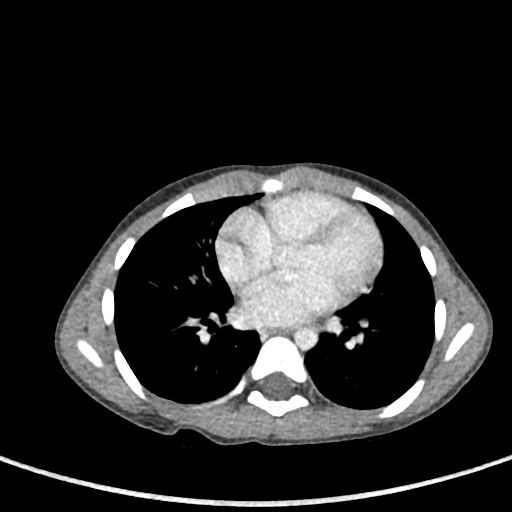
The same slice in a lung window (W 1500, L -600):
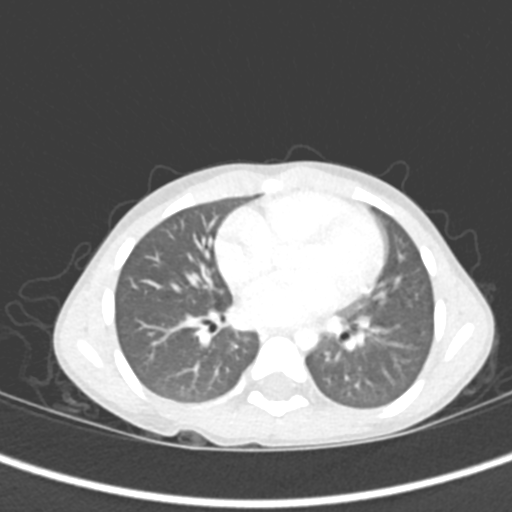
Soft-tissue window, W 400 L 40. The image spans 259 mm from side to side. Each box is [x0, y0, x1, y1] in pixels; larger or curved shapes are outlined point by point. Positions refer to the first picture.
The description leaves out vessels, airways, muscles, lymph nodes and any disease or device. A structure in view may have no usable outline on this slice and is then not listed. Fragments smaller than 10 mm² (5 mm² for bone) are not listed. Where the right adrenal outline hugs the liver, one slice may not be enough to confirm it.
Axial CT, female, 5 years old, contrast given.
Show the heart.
Outline 293,189 327,192 364,209 381,237 382,260 377,274 366,288 328,316 301,326 263,325 246,313 224,277 216,257 215,239 222,224 237,209 268,194.
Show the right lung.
Outline 243,196 251,199 229,212 217,228 215,238 210,237 207,241 213,245 217,269 231,294 232,303 222,314 211,309 206,315 187,315 170,330 195,328 194,334 203,346 207,346 222,329 255,332 259,340 257,354 237,382 222,395 205,401 177,401 163,397 141,382 118,342 114,321 118,276 139,240 169,216 198,204 with a hole 201,265 212,280 211,287 201,277 with a hole 192,273 200,278 195,286 187,278.
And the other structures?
- Spinal canal: [261, 374, 292, 399]
- Esophagus: [268, 328, 295, 337]
- Left lung: outline 373,208 390,216 419,251 433,292 433,339 415,380 398,397 377,407 351,407 333,401 318,388 305,360 324,336 338,338 350,327 342,313 354,304 360,308 359,300 369,296 376,285 386,259 387,245 385,232 371,211 with a hole 361,315 367,316 370,326 379,331 367,336 362,346 350,352 341,344 355,331 355,321
- Skeleton: [78, 341, 100, 365]; [102, 291, 113, 322]; [115, 239, 133, 267]; outline 117,351 122,355 137,379 141,388 141,395 136,393 128,385 120,373 115,360 115,353; [164, 194, 193, 215]; [236, 384, 242, 392]; outline 253,392 258,392 266,399 273,401 286,401 294,396 300,396 305,399 306,403 304,405 289,410 281,415 273,415 249,401 249,396; [252, 337, 305, 381]; [263, 180, 281, 191]; [353, 188, 391, 212]; outline 420,381 422,382 422,386 419,393 404,409 388,417 384,417 382,415 383,411 388,406 402,396 417,382; [421, 247, 435, 273]; [434, 302, 445, 337]; outline 467,324 472,326 471,333 457,351 448,358 446,356 446,353 452,340 457,333
- Outer skin contour: outline 301,162 354,170 399,192 426,217 480,293 492,322 489,349 474,375 447,403 399,431 368,441 321,447 224,445 190,432 162,434 145,429 101,405 71,379 56,352 58,319 94,256 133,208 164,186 207,169